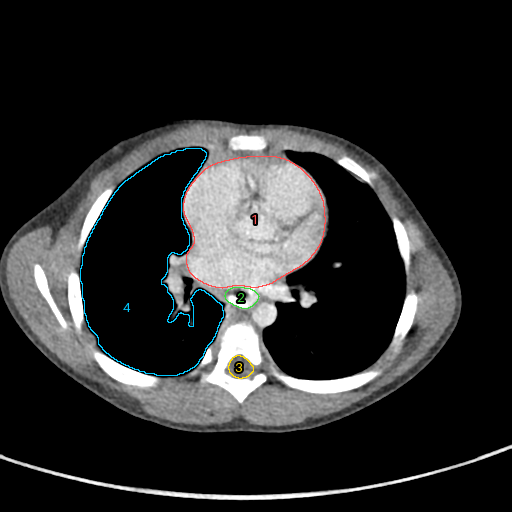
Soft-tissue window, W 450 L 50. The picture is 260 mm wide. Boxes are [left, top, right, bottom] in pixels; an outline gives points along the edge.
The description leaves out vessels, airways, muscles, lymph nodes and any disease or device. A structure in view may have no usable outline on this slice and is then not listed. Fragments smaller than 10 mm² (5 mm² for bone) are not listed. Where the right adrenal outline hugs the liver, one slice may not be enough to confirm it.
Transverse CT slice, 4 y, male, contrast given.
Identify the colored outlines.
1: heart
2: esophagus
3: spinal canal
4: right lung
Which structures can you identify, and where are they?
Right lung: outline 185,148 201,148 206,156 181,198 181,217 189,234 189,245 181,254 172,252 168,256 167,272 161,280 173,299 173,309 167,320 172,321 181,312 189,315 188,324 192,326 190,298 198,289 222,305 223,317 215,336 194,367 177,375 156,375 117,361 98,344 84,313 80,268 88,237 118,187 158,157; about 51.7 cm² on this slice
Heart: outline 246,156 284,158 311,178 323,200 323,236 307,261 272,283 258,287 211,286 195,278 186,264 186,254 194,237 184,215 184,197 191,183 208,166; about 39.7 cm² on this slice
Esophagus: [224, 287, 259, 308]; about 1.5 cm² on this slice
Spinal canal: [228, 355, 253, 378]
Left lung: outline 294,154 321,156 373,193 391,226 403,268 401,309 389,342 366,367 340,377 310,379 291,375 276,362 264,341 264,331 278,319 279,305 295,303 301,310 309,310 318,303 318,293 310,287 308,280 296,275 316,259 331,232 332,212 328,196 317,179 292,158 with a hole 334,259 343,261 344,266 332,270 329,263; about 45.7 cm² on this slice
Skeleton: outline 36,264 42,269 46,277 49,293 66,323 65,328 62,327 58,321 48,302 36,284 34,277 34,267; [68, 272, 82, 329]; outline 107,189 111,190 109,196 83,242 80,246 78,246 81,238 81,231 88,212 98,197; outline 95,352 102,354 126,368 153,377 156,380 153,385 146,387 140,387 123,383 109,375 102,368 94,357; [202, 349, 211, 364]; outline 240,323 249,324 257,335 261,361 256,365 253,364 241,353 238,353 229,360 224,368 224,372 236,379 252,380 258,374 265,376 265,380 241,402 224,388 203,380 205,376 213,371 218,361 218,353 221,348 224,332 231,325; [230, 136, 265, 149]; outline 367,372 377,372 377,374 365,383 357,387 335,393 314,393 304,391 288,385 276,375 277,374 280,376 286,376 298,380 323,381 342,379; [339, 157, 370, 181]; outline 394,219 396,219 404,227 410,244 407,264 400,250 394,229; outline 411,294 414,294 418,299 416,304 416,310 411,325 402,338 400,338 399,335 395,335 396,327 402,313 406,298
Outer skin contour: outline 182,119 282,123 315,128 357,144 390,171 441,244 460,289 460,310 453,331 417,374 370,405 315,428 284,433 192,432 147,421 112,405 67,375 32,343 1,303 1,247 113,144 151,126